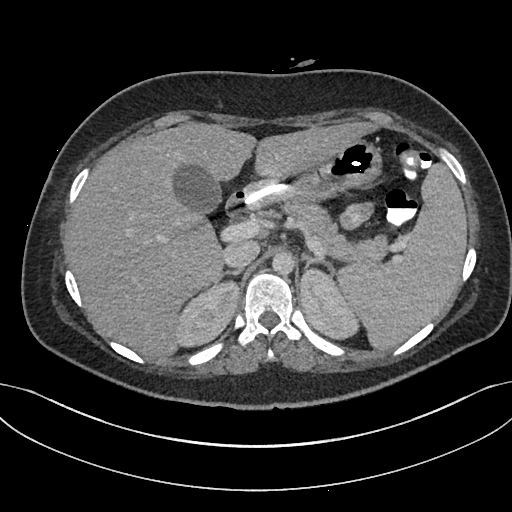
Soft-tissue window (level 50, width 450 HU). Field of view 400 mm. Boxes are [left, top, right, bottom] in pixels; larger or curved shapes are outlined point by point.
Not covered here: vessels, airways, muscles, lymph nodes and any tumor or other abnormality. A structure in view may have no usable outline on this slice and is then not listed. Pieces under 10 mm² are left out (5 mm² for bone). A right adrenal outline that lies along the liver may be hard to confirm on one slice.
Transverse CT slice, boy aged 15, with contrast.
On this slice:
| Organ or tissue | Where |
|---|---|
| Spinal canal | [258, 312, 279, 328] |
| Liver | outline 352,123 373,123 377,128 346,142 316,167 284,179 259,174 254,168 254,154 228,181 220,180 202,163 188,160 177,163 169,176 171,197 183,210 207,219 221,247 221,271 183,303 175,325 177,347 171,355 142,355 116,342 105,332 78,287 69,247 70,226 78,200 89,174 100,162 140,136 179,126 214,125 250,134 259,140 277,134 |
| Gallbladder | [171, 162, 221, 213] |
| Spleen | outline 437,162 443,162 449,168 463,202 466,226 463,267 450,297 426,325 389,349 375,349 361,319 346,301 336,274 344,266 387,263 402,257 423,203 422,183 431,166 |
| Stomach | outline 355,140 367,140 375,146 382,163 381,172 375,180 324,201 294,195 278,205 262,209 253,210 248,205 246,188 249,184 264,179 288,183 302,174 315,170 |
| Pancreas | outline 297,196 324,208 337,223 338,233 350,243 357,243 365,239 373,240 378,234 384,235 388,243 388,249 384,257 372,263 354,264 330,256 323,243 309,230 302,219 284,213 283,205 |
| Duodenum | [225, 187, 250, 223] |
| Small intestine | [339, 201, 375, 230] |
| Large intestine | [384, 186, 418, 226]; outline 401,140 409,143 416,150 429,152 432,158 430,166 427,169 422,169 420,167 417,168 416,177 411,181 404,176 398,159 394,152 396,144 |
| Right adrenal gland | outline 239,268 244,269 237,275 225,274 219,281 214,283 223,271 236,270 |
| Left adrenal gland | outline 302,253 304,253 310,258 325,259 334,268 334,274 332,275 324,265 319,263 312,263 305,269 306,261 301,256 |
| Right kidney | outline 225,281 234,281 239,289 237,306 227,325 215,337 201,345 191,347 181,345 177,339 176,329 178,318 185,305 207,289 |
| Left kidney | outline 310,269 325,273 336,285 343,299 356,315 358,329 353,335 344,339 335,339 319,332 309,321 301,303 300,283 304,273 |
| Bones | outline 68,271 71,273 76,283 81,303 80,305 72,297 67,288 65,278 66,273; outline 84,170 87,170 86,178 78,194 71,201 70,192 72,184 76,177; outline 112,342 126,347 134,352 142,360 140,362 135,361 118,353 111,346; outline 217,344 220,344 221,347 213,357 199,364 190,363 189,360 192,356; [236, 316, 243, 327]; outline 261,274 276,276 287,284 291,294 292,305 288,322 299,332 300,335 297,339 290,339 280,329 273,334 270,333 281,319 274,310 265,309 258,316 257,321 267,330 267,333 260,332 252,340 244,344 240,342 240,334 247,323 245,310 246,292 250,282; [268, 350, 273, 356]; outline 297,310 301,313 307,326 316,335 338,347 343,352 339,355 333,355 315,346 309,340 305,333 292,320 292,316; outline 428,324 432,324 432,328 426,336 406,350 399,353 395,353 411,337; outline 444,152 450,154 460,165 465,178 464,182 456,176 444,160 442,157; [463, 249, 475, 279] |
| Skin surface | outline 305,66 366,70 404,80 442,104 476,141 493,172 510,219 511,304 497,330 482,342 376,391 323,405 261,411 201,407 158,399 99,377 47,350 32,333 24,314 24,249 34,211 54,161 81,123 118,92 157,76 205,70 280,75 |